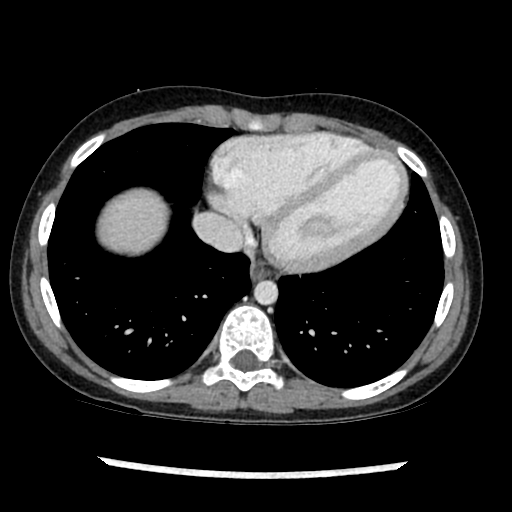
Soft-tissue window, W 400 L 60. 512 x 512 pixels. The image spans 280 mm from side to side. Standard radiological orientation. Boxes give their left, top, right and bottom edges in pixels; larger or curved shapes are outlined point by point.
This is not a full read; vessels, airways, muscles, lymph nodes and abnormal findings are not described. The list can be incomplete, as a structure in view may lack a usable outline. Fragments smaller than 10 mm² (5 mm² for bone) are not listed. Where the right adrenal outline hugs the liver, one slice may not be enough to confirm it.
Transverse CT slice, boy, 9 years old, with intravenous contrast.
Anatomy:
- Spinal canal: outline (245, 349) (250, 350) (259, 361) (256, 367) (248, 370) (243, 370) (235, 367) (231, 361) (236, 353)
- Right lung: outline (155, 124) (195, 124) (223, 130) (228, 128) (232, 133) (207, 156) (198, 196) (192, 201) (182, 201) (177, 196) (172, 198) (163, 189) (149, 183) (132, 183) (112, 191) (93, 215) (91, 237) (94, 246) (112, 258) (141, 260) (167, 240) (178, 217) (176, 207) (180, 206) (187, 211) (191, 231) (205, 245) (224, 254) (242, 254) (249, 261) (249, 290) (225, 310) (215, 332) (192, 363) (168, 377) (136, 379) (115, 373) (95, 361) (72, 336) (50, 282) (48, 241) (56, 209) (75, 170) (107, 142) (137, 128) with a hole (127, 327) (136, 330) (123, 336) (121, 333); 90.8 cm²
- Left lung: outline (414, 174) (421, 179) (427, 191) (439, 229) (443, 282) (433, 318) (407, 358) (382, 377) (348, 387) (321, 383) (294, 364) (280, 340) (276, 326) (276, 306) (280, 297) (278, 283) (285, 276) (301, 279) (331, 270) (379, 242) (402, 217) (410, 201); 58.8 cm²
- Heart: outline (307, 131) (347, 136) (389, 152) (405, 168) (407, 192) (394, 222) (363, 249) (322, 269) (285, 272) (263, 261) (245, 239) (240, 226) (210, 206) (206, 195) (207, 169) (216, 148) (234, 136); 64.9 cm²
- Esophagus: left=250, top=265, right=263, bottom=282
- Liver: outline (134, 187) (148, 187) (159, 193) (169, 206) (170, 219) (165, 234) (153, 247) (140, 255) (121, 255) (106, 249) (99, 243) (95, 231) (96, 220) (102, 206) (110, 197); 12.2 cm²
- Bones: outline (50, 204) (53, 204) (54, 207) (54, 217) (47, 240) (44, 244) (41, 244) (38, 239) (39, 223) (44, 210); outline (42, 278) (44, 278) (48, 282) (53, 294) (59, 315) (59, 326) (54, 323) (43, 301) (40, 289) (40, 281); outline (101, 135) (103, 136) (103, 139) (100, 144) (84, 159) (73, 166) (71, 164) (71, 161) (74, 154) (86, 142); outline (113, 378) (142, 381) (168, 380) (169, 384) (160, 389) (149, 392) (134, 392) (115, 384) (112, 381); outline (242, 306) (256, 308) (267, 318) (271, 330) (271, 353) (266, 360) (261, 360) (250, 349) (244, 347) (238, 350) (228, 360) (228, 363) (234, 369) (244, 373) (268, 368) (277, 379) (281, 379) (282, 385) (279, 388) (272, 383) (263, 381) (258, 381) (247, 390) (240, 389) (229, 379) (220, 379) (208, 385) (204, 382) (204, 374) (221, 361) (220, 338) (224, 323) (232, 311); left=251, top=123, right=260, bottom=128; outline (402, 370) (405, 371) (403, 376) (393, 385) (378, 394) (363, 399) (350, 399) (343, 395) (343, 393) (348, 390) (377, 382); outline (400, 147) (410, 151) (419, 159) (425, 168) (426, 173) (424, 176) (412, 169) (401, 158) (398, 153) (398, 148); outline (449, 283) (453, 287) (452, 301) (443, 321) (439, 325) (437, 325) (435, 321) (436, 311) (444, 288); outline (443, 216) (450, 223) (455, 238) (455, 249) (453, 254) (450, 256) (446, 255) (442, 244) (440, 220)
- Skin surface: outline (176, 85) (204, 86) (257, 96) (302, 93) (355, 96) (395, 110) (434, 142) (453, 170) (471, 209) (483, 270) (481, 309) (473, 338) (456, 368) (435, 390) (394, 413) (356, 421) (311, 425) (210, 423) (155, 417) (91, 399) (65, 385) (40, 362) (20, 331) (10, 297) (12, 243) (26, 196) (55, 147) (92, 111) (132, 92)